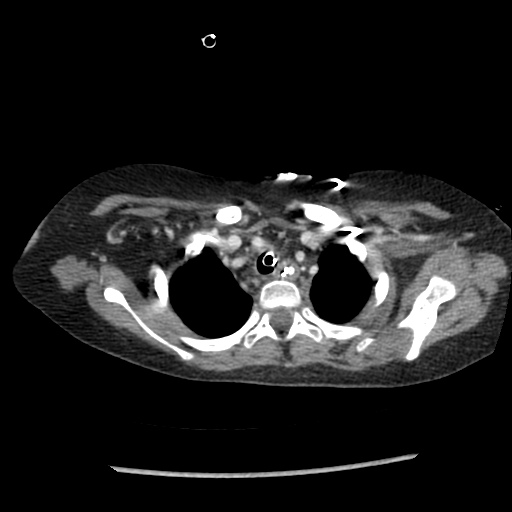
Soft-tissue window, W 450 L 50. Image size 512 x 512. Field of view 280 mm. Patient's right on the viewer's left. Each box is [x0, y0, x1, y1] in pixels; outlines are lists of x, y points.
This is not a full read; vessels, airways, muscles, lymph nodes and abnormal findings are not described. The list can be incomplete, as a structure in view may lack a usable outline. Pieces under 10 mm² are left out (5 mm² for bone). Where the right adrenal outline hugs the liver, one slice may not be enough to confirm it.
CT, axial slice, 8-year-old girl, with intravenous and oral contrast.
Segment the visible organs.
[{"structure": "right lung", "location": ["outline 206,249 211,251 229,271 237,286 251,299 249,313 243,323 234,331 219,337 208,337 186,324 170,298 170,283 174,275"], "area": "14.3 cm²"},
{"structure": "spinal canal", "location": ["[269, 308, 292, 330]"]},
{"structure": "esophagus", "location": ["[276, 260, 298, 280]"], "area": "1.1 cm²"},
{"structure": "left lung", "location": ["outline 331,246 345,246 361,264 370,281 369,293 361,308 352,317 340,322 323,318 315,309 310,297 312,282 320,269 318,262"], "area": "10.1 cm²"},
{"structure": "bones", "location": ["outline 108,287 116,289 120,292 130,309 156,335 172,346 175,346 191,354 192,356 188,359 183,358 174,349 150,335 140,325 133,315 121,304 117,302 108,301 104,297 104,291", "[154, 269, 167, 306]", "outline 254,311 259,315 259,318 247,331 249,332 252,330 259,323 262,316 264,314 267,314 268,323 275,333 274,338 268,335 264,335 257,339 251,346 246,347 244,345 246,335 244,334 240,338 238,343 235,343 227,349 218,351 200,350 183,339 192,338 207,340 229,336 238,331 246,323", "[186, 236, 205, 255]", "[216, 206, 240, 223]", "[260, 280, 299, 307]", "outline 304,308 308,308 314,315 325,322 333,325 354,327 359,331 359,333 345,339 337,339 334,337 326,337 323,332 321,334 322,337 319,341 316,341 313,338 299,332 289,337 288,334 293,323 294,315 296,313 301,315 302,310", "outline 303,204 320,205 331,209 339,217 340,221 338,225 329,230 323,229 323,224 321,222 312,220 306,216 305,208 302,205", "[345, 238, 367, 260]", "[357, 338, 371, 350]", "[375, 272, 388, 304]", "outline 434,276 451,283 455,288 455,294 438,306 434,326 422,340 417,355 412,359 408,359 406,356 412,345 414,330 408,325 401,326 399,324 409,315 416,299 428,286 430,280"]},
{"structure": "skin surface", "location": ["outline 141,163 166,164 206,174 242,178 292,173 334,179 361,170 400,168 432,176 462,190 490,207 510,225 510,299 493,347 471,365 425,383 390,388 324,388 181,379 134,365 83,343 24,298 14,283 14,266 37,226 68,191 105,170"]}]